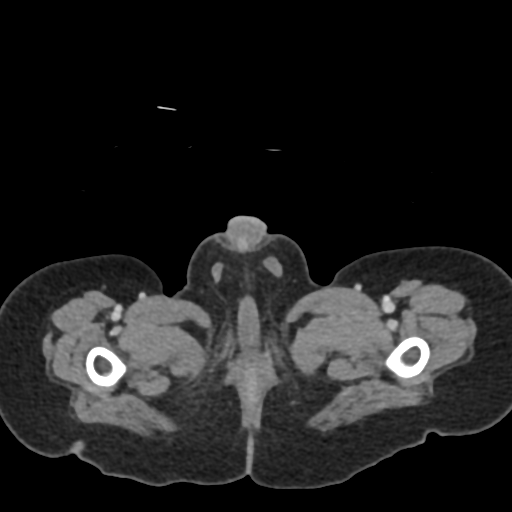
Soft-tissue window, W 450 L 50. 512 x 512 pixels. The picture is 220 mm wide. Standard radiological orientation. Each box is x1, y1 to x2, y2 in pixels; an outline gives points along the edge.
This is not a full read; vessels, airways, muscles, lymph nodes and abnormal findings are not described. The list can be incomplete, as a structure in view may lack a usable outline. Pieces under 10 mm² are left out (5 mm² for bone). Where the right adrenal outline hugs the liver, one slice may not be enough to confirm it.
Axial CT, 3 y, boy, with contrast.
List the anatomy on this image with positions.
| Label | Position |
|---|---|
| Gonads (testes) | x1=212 y1=261 x2=221 y2=282; x1=263 y1=257 x2=281 y2=277 |
| Bones | x1=86 y1=348 x2=124 y2=385; x1=387 y1=338 x2=429 y2=377 |
| Skin surface | outline [242, 217, 258, 220, 291, 240, 311, 270, 320, 277, 328, 277, 368, 254, 418, 246, 470, 250, 509, 270, 510, 416, 474, 433, 433, 437, 339, 483, 304, 490, 275, 489, 248, 481, 213, 485, 147, 485, 108, 475, 76, 459, 36, 453, 1, 425, 0, 304, 3, 296, 28, 276, 51, 264, 110, 254, 137, 259, 166, 283, 175, 284, 183, 277, 198, 246, 231, 221] |